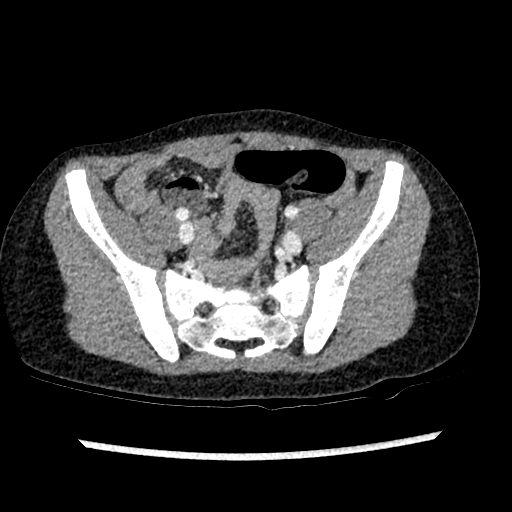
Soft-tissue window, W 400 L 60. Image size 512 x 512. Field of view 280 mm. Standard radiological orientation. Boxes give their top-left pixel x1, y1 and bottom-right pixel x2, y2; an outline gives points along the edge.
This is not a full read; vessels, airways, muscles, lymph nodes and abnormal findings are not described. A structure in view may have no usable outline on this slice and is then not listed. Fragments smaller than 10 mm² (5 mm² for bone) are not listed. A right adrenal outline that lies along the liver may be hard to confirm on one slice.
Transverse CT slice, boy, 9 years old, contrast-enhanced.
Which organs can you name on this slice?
Small intestine and large intestine.
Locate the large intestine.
Outline [318, 148, 333, 151, 345, 162, 345, 179, 333, 193, 310, 193, 256, 183, 241, 177, 233, 166, 236, 154, 242, 149].
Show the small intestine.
Outline [235, 143, 241, 147, 233, 155, 234, 173, 252, 184, 279, 189, 281, 197, 269, 254, 248, 276, 224, 283, 210, 279, 192, 257, 195, 227, 186, 206, 156, 203, 143, 213, 134, 215, 118, 203, 113, 187, 118, 176, 142, 156, 169, 154, 172, 157, 144, 179, 143, 188, 152, 191, 174, 176, 187, 174, 208, 190, 207, 211, 218, 212, 223, 197, 215, 188, 221, 169, 196, 163, 188, 157] with a hole [242, 200, 254, 208, 257, 249, 248, 257, 218, 259, 216, 249, 232, 230, 236, 210]; outline [349, 166, 355, 172, 356, 194, 354, 198, 346, 205, 338, 208, 331, 208, 325, 203, 324, 198, 334, 194, 341, 188, 347, 178].
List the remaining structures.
- Skeleton: outline [79, 169, 85, 171, 95, 209, 109, 236, 131, 260, 155, 270, 155, 281, 162, 295, 164, 314, 177, 345, 178, 355, 174, 361, 163, 358, 150, 343, 119, 272, 74, 215, 66, 174]; outline [302, 266, 306, 266, 309, 273, 309, 292, 303, 311, 292, 319, 297, 326, 295, 335, 285, 346, 248, 357, 245, 355, 247, 350, 264, 343, 261, 337, 216, 338, 213, 343, 217, 347, 234, 353, 234, 357, 228, 358, 198, 350, 178, 336, 182, 322, 170, 311, 165, 296, 168, 270, 204, 287, 242, 290, 252, 298, 256, 297, 249, 302, 262, 315, 271, 317, 280, 310, 280, 303, 268, 289] with a hole [204, 300, 217, 308, 206, 319, 193, 315, 193, 309]; outline [389, 161, 403, 166, 397, 207, 389, 223, 356, 264, 341, 311, 324, 344, 318, 351, 308, 353, 304, 346, 304, 329, 311, 314, 319, 268, 342, 255, 359, 237, 376, 204, 386, 163]
- Outer skin contour: outline [254, 109, 292, 112, 365, 136, 398, 142, 420, 153, 438, 170, 465, 210, 479, 264, 477, 312, 461, 348, 446, 362, 421, 375, 385, 381, 344, 395, 295, 400, 161, 399, 81, 385, 32, 368, 20, 353, 1, 298, 0, 244, 1, 232, 37, 176, 56, 157, 79, 146, 130, 138, 194, 116]